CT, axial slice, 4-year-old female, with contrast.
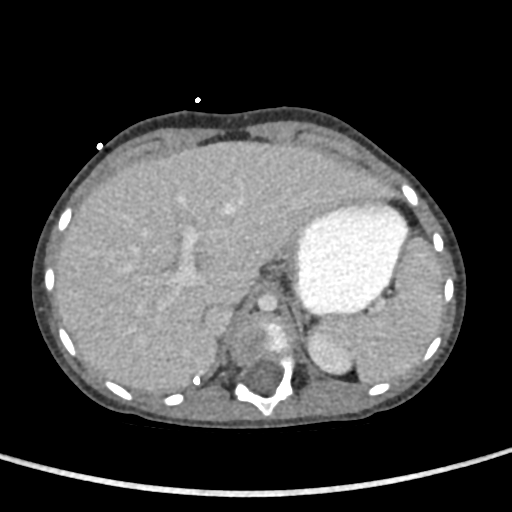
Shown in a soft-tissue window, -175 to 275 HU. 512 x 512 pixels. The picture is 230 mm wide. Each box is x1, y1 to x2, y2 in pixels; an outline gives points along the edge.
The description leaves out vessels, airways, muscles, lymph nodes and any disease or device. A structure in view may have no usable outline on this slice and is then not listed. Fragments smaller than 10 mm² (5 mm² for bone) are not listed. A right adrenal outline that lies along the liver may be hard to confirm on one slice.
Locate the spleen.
Outline [417, 233, 429, 241, 443, 269, 443, 299, 437, 329, 425, 353, 410, 369, 391, 379, 366, 384, 360, 378, 351, 349, 323, 325, 363, 316, 378, 305, 387, 303, 394, 293, 396, 274, 407, 246].
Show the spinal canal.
Outline [259, 359, 266, 359, 274, 362, 281, 368, 282, 371, 281, 381, 272, 391, 268, 393, 254, 391, 249, 388, 244, 381, 244, 373, 248, 365].
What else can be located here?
Liver: outline [232, 141, 309, 146, 386, 182, 395, 194, 337, 201, 309, 213, 260, 265, 255, 283, 238, 302, 211, 303, 204, 310, 202, 319, 217, 342, 217, 353, 197, 383, 175, 392, 139, 390, 120, 383, 95, 369, 82, 357, 58, 309, 57, 260, 70, 223, 90, 191, 116, 169, 175, 150]
Stomach: outline [364, 199, 390, 204, 402, 214, 409, 226, 407, 241, 391, 281, 382, 296, 362, 312, 333, 317, 315, 316, 300, 305, 290, 282, 288, 256, 292, 236, 311, 214, 335, 204]
Left adrenal gland: x1=288 y1=299 x2=307 y2=340
Left kidney: outline [312, 328, 319, 328, 328, 332, 347, 348, 352, 356, 353, 361, 349, 370, 340, 374, 331, 374, 315, 365, 308, 353, 306, 341, 308, 333]
Bones: x1=45 y1=270 x2=53 y2=289; x1=58 y1=209 x2=71 y2=229; x1=60 y1=330 x2=75 y2=354; x1=106 y1=382 x2=130 y2=399; x1=165 y1=394 x2=182 y2=405; outline [286, 358, 288, 358, 291, 361, 291, 375, 289, 380, 291, 393, 284, 399, 280, 400, 272, 408, 269, 414, 264, 414, 257, 406, 251, 402, 243, 401, 238, 398, 236, 394, 236, 388, 240, 384, 246, 387, 252, 393, 263, 398, 270, 398, 273, 396, 283, 378, 284, 367, 281, 362]; x1=268 y1=324 x2=285 y2=349; x1=370 y1=384 x2=388 y2=395; x1=402 y1=186 x2=417 y2=204; x1=424 y1=338 x2=439 y2=359; x1=434 y1=234 x2=442 y2=250; x1=445 y1=279 x2=453 y2=299
Skin surface: outline [273, 107, 312, 109, 345, 122, 409, 171, 438, 205, 457, 241, 466, 282, 463, 317, 449, 355, 432, 379, 412, 397, 390, 409, 355, 420, 267, 429, 208, 429, 151, 421, 100, 405, 78, 388, 59, 366, 42, 336, 34, 312, 32, 265, 38, 240, 52, 209, 95, 152, 140, 121, 178, 111, 239, 112]